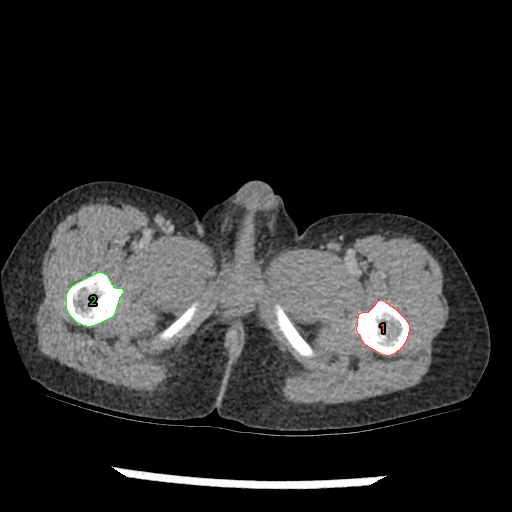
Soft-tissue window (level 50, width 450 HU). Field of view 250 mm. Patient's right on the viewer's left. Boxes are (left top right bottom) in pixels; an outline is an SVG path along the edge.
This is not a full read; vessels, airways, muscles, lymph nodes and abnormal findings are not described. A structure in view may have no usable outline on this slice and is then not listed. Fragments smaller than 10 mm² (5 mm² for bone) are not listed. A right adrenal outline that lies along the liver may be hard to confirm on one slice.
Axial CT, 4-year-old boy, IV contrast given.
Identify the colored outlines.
1: left proximal femur
2: right proximal femur
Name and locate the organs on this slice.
Right proximal femur: (65 272 123 326)
Left proximal femur: (356 300 409 355)
Other bones: outline M194 305L195 309L190 319L173 335L167 338H163V333L178 320L188 309Z; outline M277 306L282 310L298 334L308 345L311 350L310 355H302L285 336L278 323Z
Skin surface: outline M93 182H119L146 188L195 209L209 208L247 184L260 183L270 188L289 214L301 224L355 213L396 214L418 220L447 242L477 293L489 332V352L481 375L470 392L453 404L371 425L316 431L258 429L219 417L153 419L95 407L59 395L38 382L22 358L1 300V264L31 222L50 203L74 188Z